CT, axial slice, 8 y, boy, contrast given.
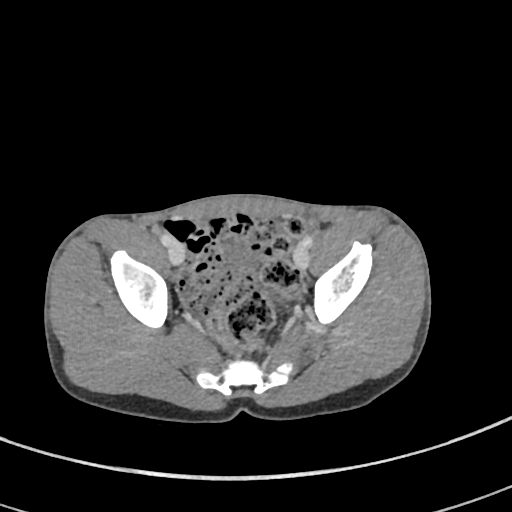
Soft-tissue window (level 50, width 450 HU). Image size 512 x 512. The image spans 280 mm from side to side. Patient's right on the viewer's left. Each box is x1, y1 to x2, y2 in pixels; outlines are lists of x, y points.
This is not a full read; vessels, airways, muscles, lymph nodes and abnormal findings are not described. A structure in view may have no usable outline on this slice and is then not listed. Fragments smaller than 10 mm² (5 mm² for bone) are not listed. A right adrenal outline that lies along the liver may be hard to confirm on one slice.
Structures:
| Structure | Location |
|---|---|
| Small bowel | outline [235, 212, 281, 218, 283, 229, 270, 239, 273, 253, 258, 268, 258, 284, 223, 315, 209, 316, 201, 323, 184, 308, 174, 287, 178, 270, 186, 258, 185, 246, 161, 223, 166, 218, 211, 218]; area 25.0 cm² |
| Large bowel | outline [290, 214, 319, 222, 319, 227, 301, 237, 291, 251, 291, 260, 304, 277, 304, 291, 295, 299, 277, 302, 276, 323, 257, 349, 244, 354, 226, 353, 212, 340, 205, 322, 209, 318, 224, 316, 260, 284, 260, 268, 274, 254, 272, 238, 284, 230, 283, 219]; area 17.6 cm² |
| Bone | outline [119, 250, 151, 268, 164, 281, 167, 289, 167, 312, 160, 326, 150, 327, 140, 321, 127, 309, 120, 298, 111, 267, 112, 256]; outline [234, 362, 253, 363, 260, 370, 262, 374, 261, 378, 265, 383, 269, 381, 270, 375, 281, 365, 288, 364, 291, 368, 287, 375, 287, 380, 284, 383, 271, 386, 260, 393, 256, 392, 256, 386, 252, 383, 232, 385, 230, 387, 229, 394, 225, 394, 214, 388, 203, 387, 198, 382, 197, 377, 199, 374, 205, 372, 215, 376, 217, 378, 217, 383, 221, 384, 224, 381, 224, 372]; outline [355, 242, 368, 244, 371, 247, 371, 268, 368, 277, 361, 290, 344, 310, 332, 321, 323, 323, 319, 320, 314, 309, 316, 282, 348, 254] |
| Body surface (skin) | outline [222, 194, 265, 194, 318, 205, 377, 206, 398, 216, 413, 231, 427, 260, 431, 312, 425, 342, 415, 364, 392, 389, 362, 407, 305, 419, 276, 421, 241, 415, 218, 423, 172, 423, 101, 409, 79, 401, 62, 388, 52, 370, 46, 346, 44, 294, 50, 264, 64, 239, 81, 224, 97, 216, 165, 210] |